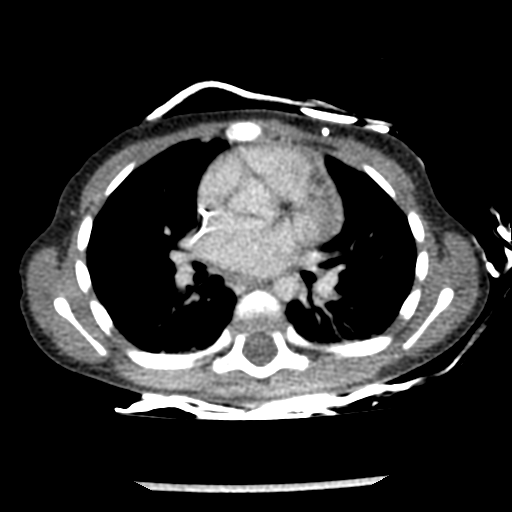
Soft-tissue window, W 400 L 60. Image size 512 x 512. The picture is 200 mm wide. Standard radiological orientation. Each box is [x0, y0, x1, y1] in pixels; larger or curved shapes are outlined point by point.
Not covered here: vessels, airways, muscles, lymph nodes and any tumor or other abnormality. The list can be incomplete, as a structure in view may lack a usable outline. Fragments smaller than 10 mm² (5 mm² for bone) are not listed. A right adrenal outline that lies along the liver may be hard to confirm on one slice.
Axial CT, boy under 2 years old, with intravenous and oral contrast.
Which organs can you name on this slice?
Spinal canal, right lung, left lung, heart and esophagus.
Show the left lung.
Outline 329,160 336,160 369,177 405,216 415,246 413,278 407,295 390,323 383,330 368,335 346,337 337,332 330,336 308,336 296,328 287,313 288,305 297,302 316,316 321,311 327,314 328,305 341,297 337,286 348,264 338,260 343,254 340,250 326,246 340,233 346,217 342,196 328,170.
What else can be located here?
Spinal canal: [242, 330, 278, 366]
Right lung: outline 190,140 202,144 220,140 224,147 199,177 195,190 195,224 167,251 174,268 176,294 171,310 174,312 202,298 200,286 194,280 196,264 203,266 208,276 218,276 235,301 229,320 210,343 145,349 132,342 116,326 98,297 88,268 88,245 94,221 112,193 150,160
Heart: outline 257,142 285,144 305,152 329,191 335,215 333,234 328,239 308,245 290,267 272,278 252,277 210,265 188,247 196,222 198,190 207,170 224,152
Esophagus: [237, 276, 263, 290]
Bones: outline 58,297 62,297 66,300 69,305 70,311 77,322 90,336 103,347 106,352 104,355 101,355 72,323 56,311 54,307 54,300; [75, 260, 90, 292]; [77, 216, 91, 250]; [90, 300, 111, 334]; outline 131,163 133,164 133,167 127,175 108,194 106,194 106,189 113,179 126,166; outline 226,329 229,332 231,338 229,342 216,351 198,357 194,360 193,365 189,368 177,370 158,370 145,368 136,363 128,354 128,352 132,350 152,354 195,354 211,347; outline 274,332 279,332 281,334 285,345 290,351 306,357 308,360 306,368 303,370 280,368 265,377 256,377 240,369 234,369 223,373 218,373 213,370 212,366 214,361 224,357 231,351 235,338 239,334 245,334 241,349 243,356 255,366 260,367 268,364 278,352 272,335; [231, 123, 259, 139]; [237, 290, 279, 317]; [287, 327, 308, 345]; outline 380,336 386,336 390,338 390,342 383,349 370,355 339,356 335,352 329,351 327,349 332,346 369,340; outline 365,165 373,168 391,186 394,191 393,196 389,194 364,169; [400, 289, 420, 319]; outline 446,287 450,288 453,292 453,296 448,305 427,325 417,339 408,348 404,348 403,345 419,329 434,309 440,292; [408, 212, 424, 241]; [416, 251, 428, 280]; [486, 263, 493, 274]
Skin surface: outline 236,109 281,110 368,126 393,135 417,155 436,198 473,234 486,259 500,269 505,260 502,244 511,248 511,269 500,282 489,277 489,292 481,312 449,348 387,381 363,385 347,393 305,393 247,410 230,403 215,403 189,395 138,392 118,387 63,367 37,345 20,308 20,262 27,248 51,222 62,191 85,161 118,133 142,120